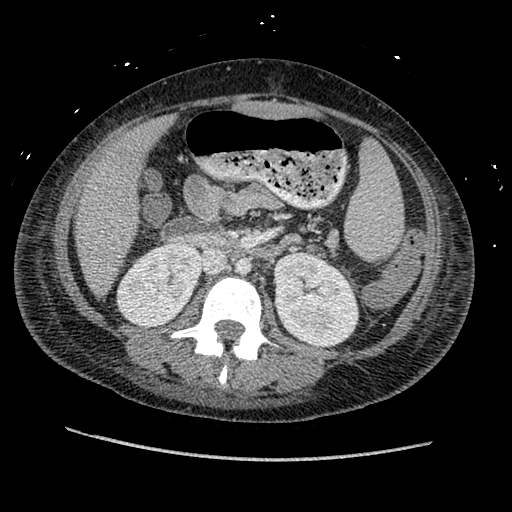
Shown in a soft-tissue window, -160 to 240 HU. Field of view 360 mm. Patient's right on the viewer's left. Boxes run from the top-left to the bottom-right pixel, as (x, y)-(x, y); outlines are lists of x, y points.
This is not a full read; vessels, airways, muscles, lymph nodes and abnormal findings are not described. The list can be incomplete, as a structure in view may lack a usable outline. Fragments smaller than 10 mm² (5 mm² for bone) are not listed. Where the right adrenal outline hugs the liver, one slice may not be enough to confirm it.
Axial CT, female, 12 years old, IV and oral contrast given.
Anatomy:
Liver at outline (173, 113) (178, 113) (177, 118) (148, 153) (137, 182) (137, 233) (116, 278) (98, 301) (84, 278) (75, 246) (75, 219) (82, 193) (97, 163) (119, 137) (148, 120); (231, 101)-(327, 119). Spleen at outline (367, 136) (375, 139) (388, 156) (397, 176) (404, 208) (404, 229) (398, 249) (382, 265) (360, 259) (344, 239) (346, 213) (359, 182) (359, 147). The stomach is at outline (212, 110) (266, 120) (309, 118) (332, 127) (342, 138) (347, 157) (346, 177) (337, 197) (325, 207) (302, 209) (285, 202) (260, 181) (227, 184) (206, 176) (194, 161) (185, 134) (187, 125) (195, 116). Duodenum: outline (180, 217) (190, 217) (217, 224) (229, 237) (242, 244) (255, 247) (275, 244) (280, 247) (280, 252) (273, 257) (265, 258) (234, 252) (220, 247) (164, 240) (161, 236) (162, 228) (169, 221). Small intestine: outline (193, 174) (202, 176) (210, 186) (215, 185) (224, 190) (237, 191) (251, 183) (258, 184) (283, 203) (284, 206) (270, 211) (264, 208) (253, 208) (245, 215) (221, 213) (216, 221) (205, 220) (191, 211) (182, 192) (186, 178); (281, 233)-(301, 247); (326, 228)-(339, 249). Large intestine: (141, 168)-(170, 228); outline (411, 229) (422, 230) (426, 235) (425, 254) (417, 281) (406, 295) (392, 305) (379, 310) (368, 308) (361, 296) (362, 290) (375, 281) (393, 260) (402, 246) (405, 234). Right kidney: outline (169, 243) (189, 245) (199, 252) (201, 268) (197, 282) (184, 306) (172, 320) (153, 327) (137, 325) (121, 313) (117, 302) (118, 287) (124, 275) (139, 259). Left kidney: outline (293, 253) (306, 253) (320, 258) (336, 269) (350, 286) (358, 316) (353, 331) (344, 340) (329, 346) (312, 345) (292, 335) (282, 324) (275, 303) (274, 269) (282, 257). Skeleton at outline (225, 278) (236, 278) (249, 283) (259, 298) (260, 332) (267, 340) (257, 348) (255, 359) (241, 358) (234, 352) (234, 346) (239, 344) (246, 329) (239, 321) (233, 319) (218, 320) (213, 326) (217, 334) (216, 340) (222, 350) (219, 356) (197, 353) (195, 351) (197, 340) (194, 337) (172, 337) (174, 332) (192, 328) (199, 323) (209, 291); (219, 367)-(226, 383). The outer skin contour is at outline (240, 58) (275, 58) (308, 64) (374, 95) (400, 114) (420, 135) (442, 165) (461, 200) (471, 231) (475, 265) (467, 314) (441, 359) (415, 383) (388, 399) (356, 411) (296, 423) (235, 423) (178, 415) (129, 401) (63, 367) (40, 348) (22, 319) (14, 287) (16, 242) (30, 200) (62, 150) (95, 118) (136, 90) (184, 70).